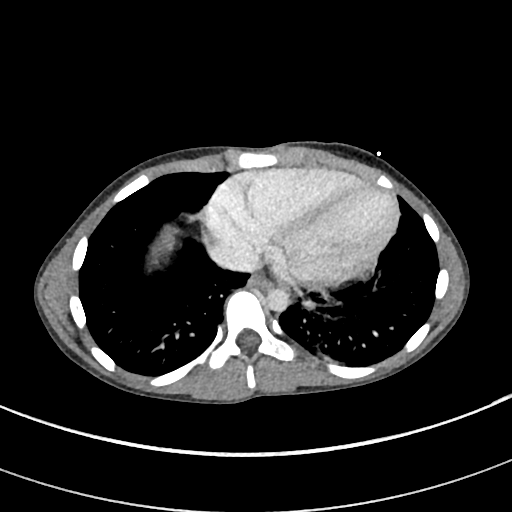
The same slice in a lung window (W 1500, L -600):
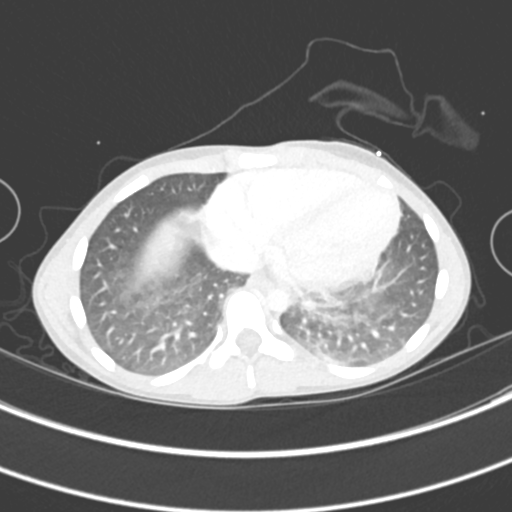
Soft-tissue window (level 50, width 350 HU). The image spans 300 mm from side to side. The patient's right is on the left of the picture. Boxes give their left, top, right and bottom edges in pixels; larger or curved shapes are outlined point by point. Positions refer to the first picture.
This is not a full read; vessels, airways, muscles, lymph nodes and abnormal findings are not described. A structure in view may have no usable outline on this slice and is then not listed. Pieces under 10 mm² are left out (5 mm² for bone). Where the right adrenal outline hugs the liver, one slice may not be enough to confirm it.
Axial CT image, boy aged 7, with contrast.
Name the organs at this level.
Right lung, liver, heart, spinal canal, esophagus and left lung.
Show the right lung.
Outline (182, 172) (222, 172) (225, 178) (199, 208) (181, 210) (158, 226) (145, 245) (137, 278) (141, 282) (170, 274) (191, 241) (198, 244) (218, 268) (246, 274) (247, 278) (242, 285) (231, 287) (219, 295) (221, 319) (211, 342) (198, 355) (164, 373) (147, 375) (119, 365) (94, 339) (80, 299) (80, 269) (90, 237) (111, 209) (157, 178) with a hole (177, 328) (181, 329) (178, 340) (172, 333) with a hole (165, 333) (169, 335) (165, 339) (166, 347) (153, 351).
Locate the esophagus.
At left=252, top=275, right=270, bottom=287.
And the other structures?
- Liver: left=151, top=225, right=176, bottom=259
- Heart: outline (282, 167) (319, 168) (351, 174) (377, 184) (393, 196) (398, 214) (395, 227) (367, 267) (341, 280) (298, 282) (250, 266) (218, 240) (207, 215) (208, 205) (217, 188) (243, 172)
- Spinal canal: left=236, top=329, right=260, bottom=350
- Left lung: outline (401, 200) (422, 220) (437, 254) (433, 304) (424, 322) (395, 352) (366, 365) (354, 364) (351, 357) (337, 357) (322, 339) (312, 343) (308, 339) (300, 341) (290, 336) (280, 324) (280, 316) (290, 307) (297, 306) (312, 319) (343, 325) (348, 318) (344, 310) (350, 304) (365, 300) (386, 287) (379, 283) (384, 269) (380, 265) (380, 256) (398, 231)
- Bones: left=70, top=296, right=85, bottom=327; outline (84, 237) (86, 239) (87, 244) (85, 255) (81, 265) (77, 269) (74, 269) (72, 265) (73, 255) (78, 243); left=92, top=348, right=114, bottom=370; outline (142, 175) (144, 175) (148, 180) (146, 184) (124, 198) (117, 201) (114, 200) (116, 195) (123, 188); outline (218, 328) (221, 328) (221, 338) (208, 353) (203, 362) (196, 363) (182, 377) (169, 384) (158, 386) (154, 385) (151, 382) (154, 379) (172, 372) (198, 358) (213, 343) (218, 333); outline (241, 291) (249, 292) (256, 297) (264, 315) (267, 330) (277, 340) (283, 342) (292, 350) (293, 356) (291, 359) (279, 359) (259, 351) (258, 348) (262, 342) (261, 336) (254, 329) (244, 327) (235, 337) (235, 344) (239, 348) (239, 353) (230, 354) (219, 367) (213, 368) (210, 366) (212, 353) (223, 344) (228, 335) (226, 315) (228, 302) (234, 294); left=239, top=153, right=276, bottom=167; left=247, top=366, right=255, bottom=387; left=273, top=320, right=280, bottom=333; left=329, top=365, right=373, bottom=378; left=377, top=176, right=391, bottom=187; outline (426, 324) (429, 327) (424, 338) (414, 349) (408, 351) (406, 345) (410, 338) (422, 326); left=424, top=214, right=439, bottom=240; left=436, top=270, right=448, bottom=298
- Skin surface: outline (297, 141) (349, 144) (378, 155) (430, 201) (453, 232) (467, 263) (467, 298) (453, 326) (427, 353) (394, 374) (354, 387) (266, 395) (238, 403) (209, 405) (129, 393) (95, 377) (58, 347) (36, 308) (36, 276) (56, 243) (109, 184) (136, 165) (168, 152) (204, 146) (262, 147)